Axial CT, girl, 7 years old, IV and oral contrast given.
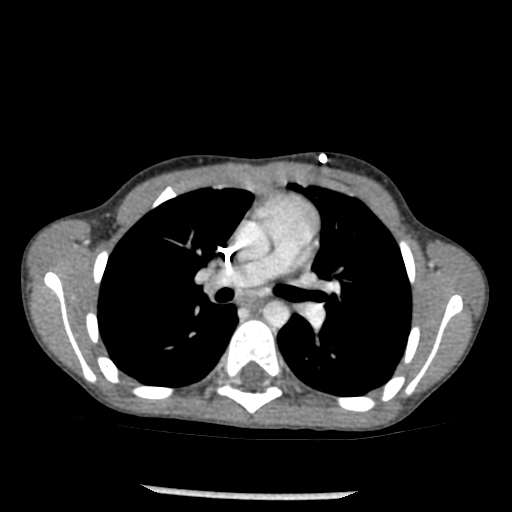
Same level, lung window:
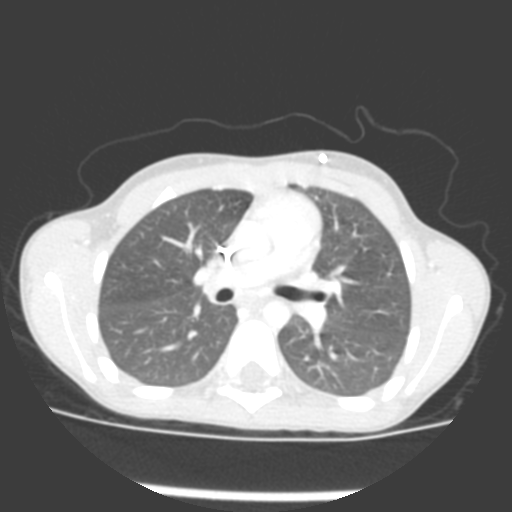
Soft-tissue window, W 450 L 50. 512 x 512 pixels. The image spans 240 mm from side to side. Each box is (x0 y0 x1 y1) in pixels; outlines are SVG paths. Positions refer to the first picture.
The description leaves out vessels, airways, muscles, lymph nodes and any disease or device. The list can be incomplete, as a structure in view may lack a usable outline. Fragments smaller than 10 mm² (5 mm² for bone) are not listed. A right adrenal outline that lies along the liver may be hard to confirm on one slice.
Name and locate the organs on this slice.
- Spinal canal: (237 361 267 391)
- Right lung: outline M202 188H234L253 196L250 206L224 244L215 248L213 256L193 277V282L212 302L222 288L233 292L230 302L235 307L237 323L217 362L202 378L176 387L148 385L121 370L110 357L102 339L98 324L102 278L114 248L142 217L168 200Z
- Left lung: outline M309 186L332 190L362 202L393 237L409 282L411 319L403 353L390 377L361 395H335L306 384L292 371L278 345V332L294 314L302 317L315 334L326 319L323 301H290L277 294L282 285L337 295L341 290L336 278H322L312 268L320 248L321 218L315 205L299 190Z
- Heart: outline M281 191L300 195L315 210L319 223L313 251L287 273L257 285L242 287L228 272V246L247 216L267 198Z
- Esophagus: (239 293 259 310)
- Bones: outline M48 272L54 273L61 283L67 322L84 361L95 376V380L93 381H90L85 377L79 358L69 340L62 317L60 300L55 292L48 287L44 282V277Z; (86 313 97 342); (93 251 107 282); (98 357 117 382); (134 386 171 399); (153 187 175 206); outline M226 385L233 389L252 394L264 393L268 388L275 387L281 392V394L266 402L255 411L250 412L234 399L226 395H222L218 392L219 388Z; (226 320 278 376); (339 397 373 411); (382 376 404 400); (400 242 415 281); outline M454 295H458L461 298L462 308L448 320L443 329L440 341L431 361L413 390L408 394L405 390L412 380L420 372L427 361L434 347L448 302L450 298Z; (405 327 419 362)
- Skin surface: outline M303 152L345 154L377 168L395 185L424 224L464 248L485 275L487 306L469 351L455 371L404 419L374 431L344 432L246 430L137 417L116 411L95 399L42 349L24 312L21 266L26 247L43 227L101 203L139 172L171 158L187 155L261 158Z